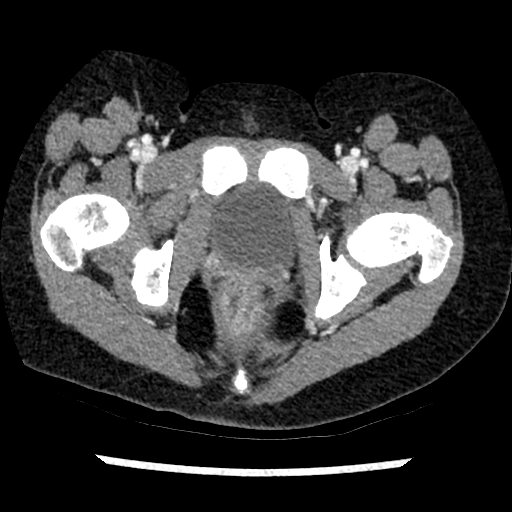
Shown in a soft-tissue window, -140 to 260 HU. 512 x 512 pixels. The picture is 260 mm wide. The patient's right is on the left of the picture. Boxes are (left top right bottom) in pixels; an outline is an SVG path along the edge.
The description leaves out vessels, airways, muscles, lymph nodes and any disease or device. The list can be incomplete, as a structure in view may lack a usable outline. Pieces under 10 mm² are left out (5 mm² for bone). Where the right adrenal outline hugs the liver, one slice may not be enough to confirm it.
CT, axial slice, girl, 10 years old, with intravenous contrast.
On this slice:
| Label | Position |
|---|---|
| Right proximal femur | outline M81 193H102L117 199L127 211L129 225L115 242L87 250L83 256L82 269L64 271L55 265L44 249L40 229L50 213L63 200Z |
| Urinary bladder | outline M252 181L263 182L276 189L285 200L291 217L295 244L289 261L276 271L226 265L215 256L212 249L214 227L225 198L236 186Z |
| Rectum | outline M238 277L256 280L261 283L264 290V305L261 315L250 335L243 342L234 338L226 328L218 302L220 284Z |
| Left proximal femur | outline M394 211L418 214L451 238V256L442 274L434 281H418L422 263L419 254L381 268L365 267L349 254L346 240L353 230L374 214Z |
| Other bones | outline M168 240L173 242L172 258L168 275V297L160 306L143 304L138 301L135 290L131 284L135 267L133 260L142 248L159 250Z; outline M215 146L234 147L243 157L247 168V175L244 181L231 185L217 195L208 193L202 186L203 154Z; (234 370 246 391); outline M281 147L293 148L303 154L307 160V184L310 187L306 189L305 195L299 198H291L283 194L270 182L260 180L258 176L260 163L266 153Z; outline M325 236H327L330 242V259L334 262L341 254L353 268L361 273L366 283L359 289L355 297L340 311L323 319L315 315V307L321 293L319 247Z |
| Skin surface | outline M109 51L132 52L161 60L177 69L197 88L226 82H250L278 85L307 94L347 74L399 72L426 78L447 89L477 129L510 211V299L493 327L460 361L425 387L369 413L295 431H249L200 423L86 389L32 368L20 353L1 300V211L22 153L46 110L86 65Z |